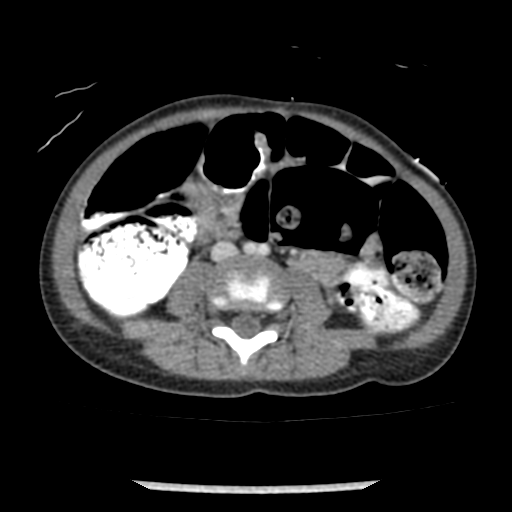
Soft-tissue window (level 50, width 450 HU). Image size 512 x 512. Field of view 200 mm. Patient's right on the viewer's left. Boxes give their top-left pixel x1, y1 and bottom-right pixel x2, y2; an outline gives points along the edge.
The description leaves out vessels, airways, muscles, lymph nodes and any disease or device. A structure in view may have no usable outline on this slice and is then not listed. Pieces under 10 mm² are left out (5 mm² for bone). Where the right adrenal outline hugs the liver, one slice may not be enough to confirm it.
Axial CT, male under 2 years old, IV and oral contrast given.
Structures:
| Organ or tissue | Where |
|---|---|
| Large bowel | outline [189, 121, 209, 124, 203, 151, 185, 182, 186, 196, 198, 218, 189, 256, 161, 299, 141, 313, 113, 315, 89, 295, 79, 276, 77, 244, 83, 203, 104, 168, 132, 142, 154, 130]; outline [306, 164, 334, 167, 369, 182, 399, 178, 416, 189, 436, 213, 447, 241, 447, 277, 441, 292, 423, 308, 407, 330, 398, 334, 372, 331, 336, 300, 333, 285, 346, 268, 347, 261, 343, 257, 256, 243, 241, 231, 238, 209, 249, 187, 261, 176, 284, 167] |
| Small bowel | outline [245, 110, 275, 111, 317, 120, 377, 150, 393, 164, 397, 173, 371, 179, 326, 163, 281, 165, 255, 177, 241, 194, 235, 211, 238, 237, 197, 247, 195, 239, 200, 215, 188, 194, 188, 181, 200, 164, 213, 124, 228, 114]; outline [308, 254, 330, 256, 343, 260, 344, 266, 333, 279, 330, 291, 327, 291, 324, 288, 315, 271, 307, 261, 306, 256] |
| Bone | outline [218, 326, 230, 328, 239, 337, 243, 339, 250, 339, 260, 332, 266, 330, 275, 331, 277, 337, 274, 341, 266, 343, 252, 353, 247, 359, 247, 361, 243, 364, 237, 352, 223, 338, 215, 336, 212, 333, 212, 330]; outline [260, 278, 266, 278, 268, 281, 264, 301, 255, 301, 253, 299, 248, 298, 242, 299, 232, 297, 229, 290, 229, 284, 231, 282, 237, 280, 243, 284, 253, 285] |
| Body surface (skin) | outline [215, 94, 271, 104, 324, 106, 352, 114, 415, 158, 443, 186, 469, 233, 476, 277, 473, 302, 461, 339, 449, 358, 433, 373, 409, 384, 367, 385, 318, 397, 195, 397, 158, 391, 111, 376, 78, 356, 58, 335, 42, 299, 39, 259, 46, 225, 65, 185, 98, 147, 133, 122, 168, 104] |